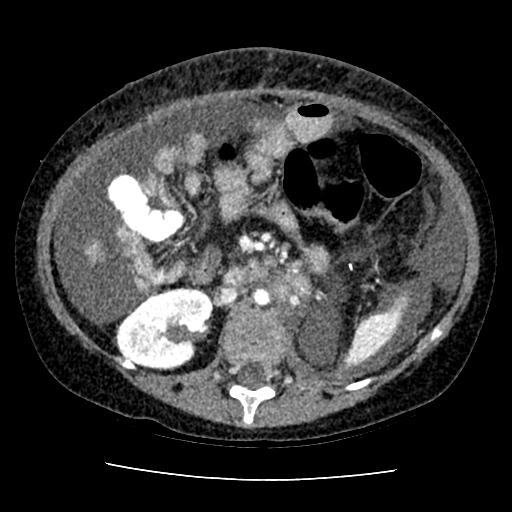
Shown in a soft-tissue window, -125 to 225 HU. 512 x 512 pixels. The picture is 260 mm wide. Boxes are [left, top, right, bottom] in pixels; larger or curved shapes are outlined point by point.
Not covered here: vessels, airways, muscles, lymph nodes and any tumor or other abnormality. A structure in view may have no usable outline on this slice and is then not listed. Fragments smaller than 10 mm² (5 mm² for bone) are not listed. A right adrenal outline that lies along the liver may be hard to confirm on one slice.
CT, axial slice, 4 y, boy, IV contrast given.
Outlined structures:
Liver: outline 91,236 97,236 101,238 106,249 105,259 96,264 91,264 85,258 83,252 83,243 87,238
Small bowel: outline 314,100 325,101 335,110 331,128 317,137 290,146 275,166 272,178 254,187 251,193 257,202 285,199 305,241 308,244 319,241 327,246 330,256 327,272 313,276 298,249 267,219 245,215 223,225 217,208 218,192 214,189 194,197 188,196 179,168 168,173 165,180 185,223 171,236 151,244 149,250 155,264 160,267 183,258 187,274 164,287 139,293 115,243 114,229 121,217 106,193 110,181 118,174 128,173 140,182 153,153 170,138 189,130 198,131 209,140 206,155 211,162 235,164 245,156 244,149 249,140 245,128 249,121 277,114 299,101
Right kidney: outline 181,288 199,290 211,301 211,315 200,329 193,331 183,325 172,325 164,334 165,339 171,343 193,343 189,360 176,367 156,369 128,359 116,343 116,332 121,322 151,296
Large bowel: outline 210,242 216,242 220,248 221,255 219,267 214,279 210,283 206,285 197,285 190,279 188,274 194,260 201,249; outline 224,138 229,138 238,144 240,149 240,157 236,161 219,162 213,158 212,149 214,145 219,140; outline 357,131 385,132 415,149 423,159 423,176 411,193 391,201 381,199 368,186 357,221 336,234 323,219 302,217 295,211 280,185 281,165 293,147 332,134 341,141 341,154 334,162 322,164 319,167 321,173 327,177 362,179 364,174 354,144
Duodenum: outline 236,263 256,268 296,266 305,274 308,280 310,295 302,303 285,306 278,303 274,299 272,292 261,283 242,287 226,286 222,283 222,278 227,269
Vertebral canal: outline 251,364 260,366 264,372 263,380 257,386 250,386 246,384 242,379 243,369 247,365
Pancreas: [247, 257, 259, 266]
Spleen: outline 402,295 407,296 408,301 401,323 396,332 379,351 365,361 356,365 345,365 344,359 358,324 368,315 384,312 397,297
Bone: [123, 359, 133, 367]; outline 234,385 244,387 252,391 267,386 272,389 275,393 272,397 262,400 257,405 251,422 247,423 244,421 244,407 242,403 236,397 233,397 230,394 230,390; [347, 379, 369, 389]; [432, 329, 441, 338]
Body surface (skin): outline 245,47 274,47 328,56 397,84 447,125 475,165 493,218 496,250 493,289 481,329 462,369 449,387 429,403 380,423 329,437 302,441 219,441 176,433 90,403 64,388 40,359 20,306 14,267 18,216 40,163 73,122 122,86 183,60